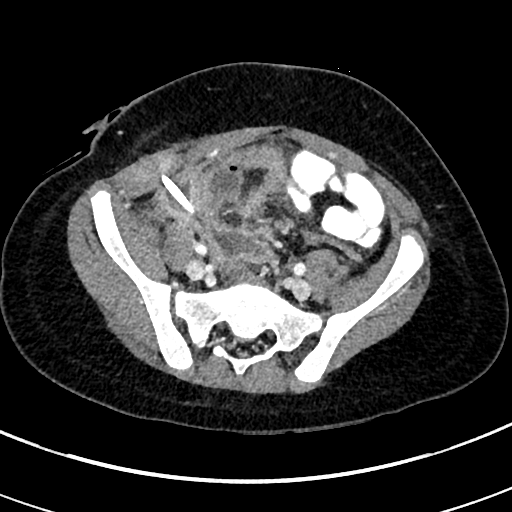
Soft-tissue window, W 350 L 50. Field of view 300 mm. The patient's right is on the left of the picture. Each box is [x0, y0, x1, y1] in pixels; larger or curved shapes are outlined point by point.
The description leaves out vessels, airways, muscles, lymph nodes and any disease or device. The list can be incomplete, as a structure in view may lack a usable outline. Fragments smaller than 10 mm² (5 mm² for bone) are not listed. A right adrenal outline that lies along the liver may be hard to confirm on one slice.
CT, axial slice, male, 7 years old, contrast given.
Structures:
The small bowel is at outline 274,138 357,172 372,182 386,208 383,236 374,251 366,252 322,229 322,216 329,206 343,206 352,211 356,208 350,200 331,189 311,196 318,211 317,220 312,223 302,223 274,205 270,206 268,214 276,229 273,244 276,259 243,274 219,270 198,235 175,221 157,219 145,211 147,200 163,186 181,205 193,212 190,202 172,179 174,176 238,148; area 62.0 cm². Large bowel: outline 300,228 307,228 321,232 349,244 362,255 363,262 357,263 353,261 342,251 335,247 324,244 319,244 314,247 307,245 302,240 300,235; area 2.9 cm². Bone: outline 99,191 105,191 110,196 115,224 132,261 147,278 170,287 171,321 186,343 192,361 184,369 172,367 166,361 138,287 106,251 98,235 91,198; outline 242,284 267,289 302,312 318,316 321,325 306,334 292,349 277,350 267,359 251,363 237,373 233,363 223,355 216,355 214,348 221,347 231,358 247,359 269,350 278,340 276,333 271,328 265,328 254,337 241,337 223,319 210,327 200,346 193,341 186,320 176,314 175,297 178,292 208,293; outline 408,235 414,239 422,252 423,259 420,266 400,287 361,317 340,338 317,380 299,379 295,371 319,343 328,319 335,314 356,308 376,292 395,262 402,237. Body surface (skin) at outline 235,62 309,66 352,76 393,102 436,151 471,206 510,296 510,330 505,341 490,367 469,386 448,397 364,423 298,433 241,435 121,415 50,381 18,353 1,326 0,251 1,240 27,197 49,173 90,150 125,104 186,74.